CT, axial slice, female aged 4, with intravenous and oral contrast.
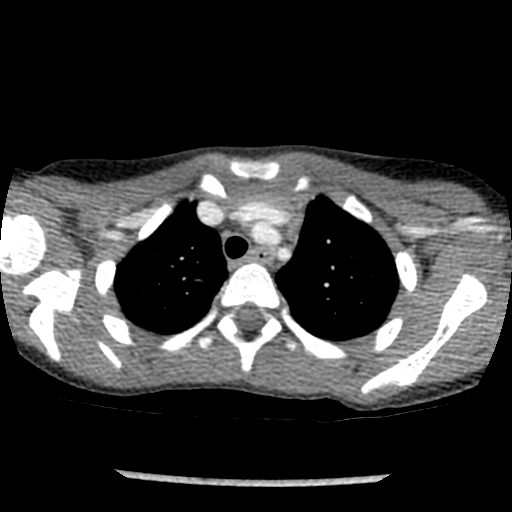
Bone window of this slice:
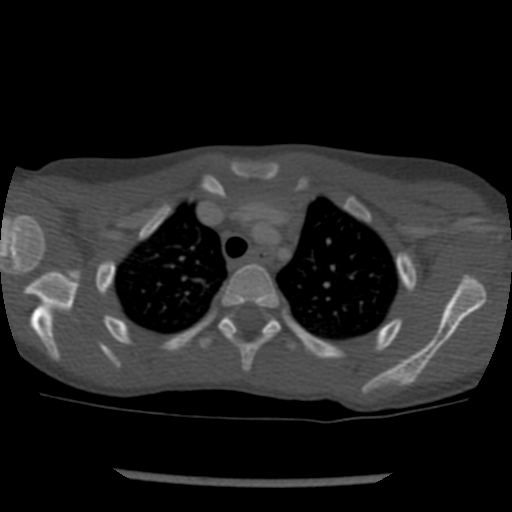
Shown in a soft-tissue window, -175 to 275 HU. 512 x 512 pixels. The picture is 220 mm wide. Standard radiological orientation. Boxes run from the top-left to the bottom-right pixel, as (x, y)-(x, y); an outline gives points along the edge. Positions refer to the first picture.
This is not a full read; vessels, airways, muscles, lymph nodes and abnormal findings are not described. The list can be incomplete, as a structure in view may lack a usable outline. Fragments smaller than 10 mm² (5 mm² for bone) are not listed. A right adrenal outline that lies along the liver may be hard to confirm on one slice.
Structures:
- Spinal canal: (238, 306)-(261, 329)
- Right lung: outline (182, 202) (193, 203) (197, 219) (219, 236) (227, 275) (207, 311) (196, 322) (180, 331) (160, 333) (138, 325) (125, 314) (114, 281) (119, 264)
- Left lung: outline (320, 196) (373, 230) (387, 247) (395, 267) (397, 289) (385, 317) (375, 328) (361, 335) (332, 339) (310, 332) (293, 316) (290, 304) (276, 281) (278, 272) (294, 255) (309, 204)
- Esophagus: (250, 245)-(275, 265)
- Skeleton: (0, 215)-(45, 274); outline (52, 270) (58, 270) (66, 276) (69, 271) (76, 270) (79, 272) (79, 285) (72, 306) (68, 310) (52, 309) (53, 339) (59, 352) (57, 360) (48, 353) (43, 342) (30, 326) (30, 316) (41, 300) (36, 295) (25, 294) (23, 292) (24, 288) (36, 278); (95, 261)-(115, 293); (99, 342)-(120, 367); (103, 315)-(131, 344); (140, 206)-(169, 238); outline (213, 311) (215, 311) (214, 317) (208, 324) (194, 335) (186, 345) (176, 350) (169, 350) (165, 346) (165, 343) (170, 339) (195, 327); (202, 175)-(225, 197); (218, 314)-(237, 341); (221, 263)-(279, 307); (231, 162)-(278, 179); outline (272, 318) (279, 323) (280, 329) (255, 351) (250, 368) (248, 370) (243, 369) (241, 361) (242, 357) (239, 348) (236, 344) (255, 342) (263, 335) (261, 331) (262, 328); outline (284, 309) (287, 315) (304, 331) (315, 338) (327, 342) (336, 347) (340, 351) (341, 355) (339, 357) (320, 358) (311, 352) (307, 351) (301, 340) (286, 323) (282, 315) (282, 311); (298, 180)-(305, 188); (343, 196)-(371, 221); outline (464, 274) (474, 277) (483, 285) (486, 301) (459, 323) (455, 331) (439, 347) (413, 382) (404, 385) (389, 382) (364, 393) (362, 387) (368, 381) (398, 364) (398, 360) (405, 359) (419, 351) (433, 338) (438, 329) (444, 306); (375, 318)-(401, 351); (396, 255)-(416, 290)
- Outer skin contour: outline (278, 144) (314, 145) (443, 162) (476, 175) (501, 196) (510, 209) (510, 306) (490, 357) (472, 385) (434, 401) (375, 411) (356, 410) (323, 400) (280, 399) (220, 389) (110, 396) (66, 384) (24, 356) (1, 305) (0, 282) (1, 205) (17, 176) (67, 159) (137, 158) (208, 146)